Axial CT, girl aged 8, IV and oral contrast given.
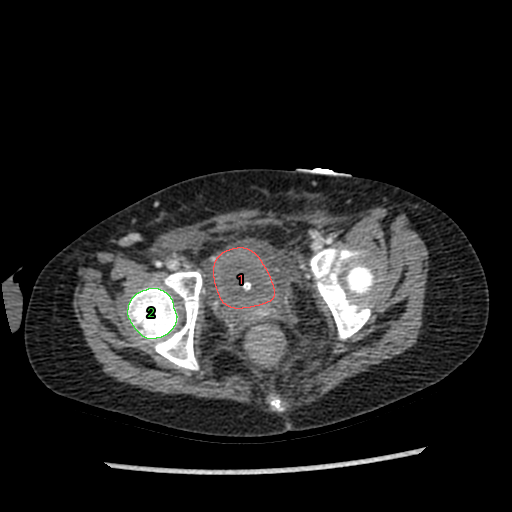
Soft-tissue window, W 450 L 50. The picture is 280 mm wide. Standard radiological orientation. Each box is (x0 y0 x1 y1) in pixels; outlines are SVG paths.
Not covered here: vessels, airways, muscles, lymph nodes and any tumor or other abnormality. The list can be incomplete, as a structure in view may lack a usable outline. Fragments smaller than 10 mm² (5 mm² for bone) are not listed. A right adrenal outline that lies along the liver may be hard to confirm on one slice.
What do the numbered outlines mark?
1: urinary bladder
2: right femoral head
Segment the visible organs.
[{"structure": "right femoral head", "location": ["(127 288 177 338)"]},
{"structure": "urinary bladder", "location": ["outline M237 247L247 248L254 252L266 268L274 288V296L270 301L250 307L234 308L226 305L220 299L213 277L214 262L222 252Z"]},
{"structure": "rectum", "location": ["(243 323 287 369)"]},
{"structure": "left femoral head", "location": ["(348 266 371 292)"]},
{"structure": "other bones", "location": ["outline M178 272H197L201 277V287L198 294V312L192 338L193 356L197 364L196 369L179 366L157 352L155 347L159 342H164L179 332L187 322L186 302L184 298L165 282L170 275Z", "(311 249 335 278)", "outline M332 273L336 275V282L344 292L348 303L358 307L355 311L356 313L366 308L369 309V316L366 321L357 331L345 338L340 337L334 316L320 293L317 285V283L320 282L322 284L332 286L333 284L329 277Z", "(340 250 352 259)"]},
{"structure": "outer skin contour", "location": ["outline M306 168L327 169L396 186L439 208L462 230L485 275L488 315L479 344L449 375L418 393L370 413L325 427L267 437H217L170 429L73 401L57 394L41 381L2 300L3 286H30L55 255L91 227L178 182L228 170Z"]}]